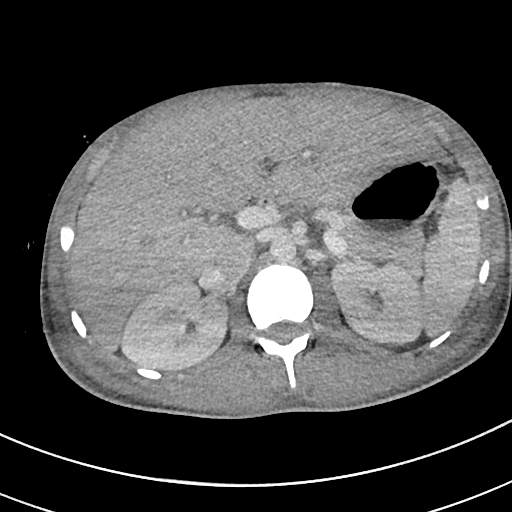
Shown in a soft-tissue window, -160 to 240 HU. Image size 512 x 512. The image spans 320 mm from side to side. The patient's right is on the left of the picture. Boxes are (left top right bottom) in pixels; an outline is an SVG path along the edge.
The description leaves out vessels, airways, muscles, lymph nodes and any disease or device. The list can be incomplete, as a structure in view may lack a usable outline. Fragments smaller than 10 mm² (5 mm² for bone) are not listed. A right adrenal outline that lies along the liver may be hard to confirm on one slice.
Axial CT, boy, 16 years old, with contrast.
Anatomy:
[{"structure": "spinal canal", "location": ["(271 321 295 343)"]},
{"structure": "liver", "location": ["outline M288 95L349 99L394 110L428 133L447 155L440 160L413 157L384 167L349 197L347 206L284 203L270 197L252 196L242 208L232 213L207 211L204 219L208 224L229 226L235 233L234 273L229 275L217 267H210L194 279H177L142 296L127 318L115 351L104 348L80 312L72 282V262L78 213L113 153L145 128L194 108L245 98Z"]},
{"structure": "spleen", "location": ["outline M457 177L467 184L477 213V271L470 294L457 317L444 331L431 337L424 330V256L428 240L438 232V220L450 185Z"]},
{"structure": "stomach", "location": ["outline M414 159L429 160L441 170L442 189L430 214L419 224L393 236L380 235L364 227L350 212L351 198L387 168Z"]},
{"structure": "pancreas", "location": ["outline M352 222L382 237H395L409 231H421L424 235L422 251L423 276L415 277L394 259L372 261L350 251L346 247L340 231Z"]},
{"structure": "right kidney", "location": ["outline M181 280L193 283L200 299L212 294L225 303L227 324L223 338L209 357L193 366L182 369L144 367L122 351V339L130 317L143 298Z"]},
{"structure": "left kidney", "location": ["outline M350 256L376 267L393 261L415 280L422 304V326L415 339L402 343H381L360 335L349 325L336 297L332 271L340 260Z"]},
{"structure": "skeleton", "location": ["(60 227 73 250)", "(72 312 85 336)", "(138 368 160 378)", "outline M275 264L294 267L305 276L311 289V309L300 322L282 319L273 322L266 328L258 329L248 308L249 289L253 279L261 270Z", "outline M304 334H308L306 345L293 358V373L295 385L292 387L290 384L286 365L283 358L276 354H268L257 340V338L262 337L284 346L289 344L295 338L302 336Z", "(430 331 449 347)", "(477 197 487 209)", "(479 260 488 282)"]},
{"structure": "outer skin contour", "location": ["outline M315 81L370 86L419 98L448 114L477 144L510 207L511 220L510 314L492 344L472 363L431 387L395 401L351 411H291L243 419H212L131 409L105 401L82 388L59 365L44 336L40 313V274L52 206L85 149L120 120L178 94L230 84Z"]}]